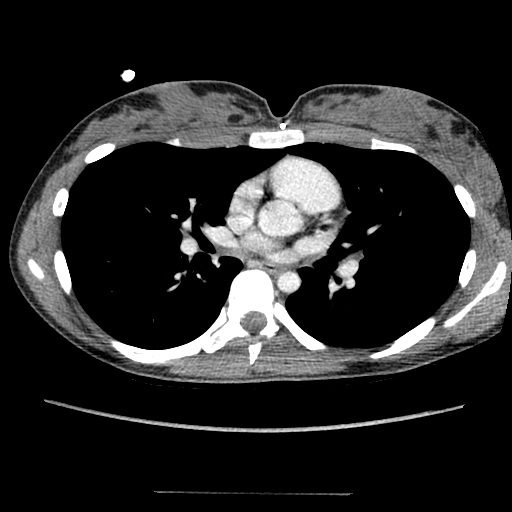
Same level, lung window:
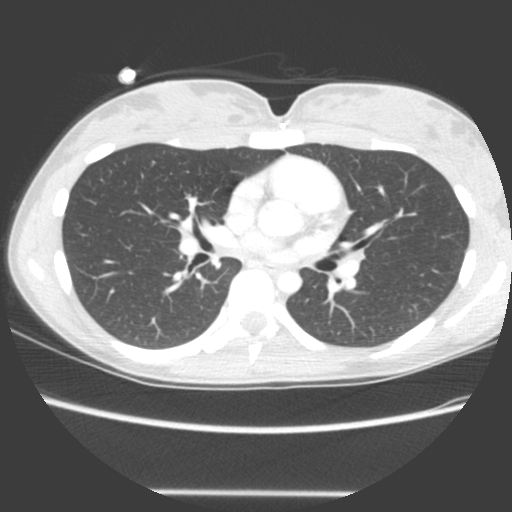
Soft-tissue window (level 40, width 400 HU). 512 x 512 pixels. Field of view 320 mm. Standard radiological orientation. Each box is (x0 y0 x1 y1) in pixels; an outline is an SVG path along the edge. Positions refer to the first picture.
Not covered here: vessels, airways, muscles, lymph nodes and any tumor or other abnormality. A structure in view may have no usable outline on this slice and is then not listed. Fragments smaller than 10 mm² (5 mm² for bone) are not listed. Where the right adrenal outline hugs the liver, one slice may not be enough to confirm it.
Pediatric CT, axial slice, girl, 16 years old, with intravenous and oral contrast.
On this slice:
- Right lung: outline M146 142L190 150L246 146L271 152V162L267 166L235 186L221 223L213 225L206 219L197 222L194 209L198 199L186 196L189 214L177 226L181 235L177 247L179 256L185 255L189 264L202 252L216 269L222 264V258H235L241 263V268L231 278L219 312L204 331L184 343L157 349L122 341L95 321L74 290L62 244L64 213L70 191L80 175L88 166L109 154Z with a hole M200 263L203 265L196 269L209 282L207 284L202 287L193 274L178 288L165 293V289L174 282L173 275L177 271L186 264L190 270Z; (200 238 213 251)
- Right breast: outline M192 80L231 83L256 93L267 103L266 120L247 126L115 135L75 154L64 151V140L68 134L106 104L150 86Z
- Heart: outline M287 157L317 162L334 176L341 193V214L334 234L320 247L294 257L272 258L243 242L230 220L231 205L236 191L245 182Z
- Spinal canal: (241 312 265 332)
- Esophagus: (260 262 284 273)
- Left lung: outline M313 143L336 144L357 150H393L424 160L449 183L469 222V242L453 288L422 321L390 341L371 347L333 345L305 331L286 307V301L302 285L300 270H315V264L332 253L331 248L352 213L342 184L326 165L310 157L284 152L291 146Z with a hole M380 221L384 224L364 238L365 229Z with a hole M341 241H355L351 249L362 247L366 256L355 276L356 287L337 292L333 298L335 305L330 311L331 304L326 301V272L334 269L335 261L345 254L339 247Z
- Left breast: outline M334 84H376L401 88L432 98L461 114L481 133L499 164L505 185L501 204L496 208L482 205L459 168L433 149L346 125L294 119V106L300 96Z
- Skeleton: (28 259 43 278); (52 188 67 215); (54 251 70 292); outline M107 143L113 144L114 146L109 153L94 161L87 162L85 160L86 156L93 149Z; outline M254 269L262 271L271 283V304H280L297 326L318 341L322 348L312 350L306 347L275 316L273 319L277 330L269 337L262 335L260 332L266 326L267 319L262 312L256 310H250L240 318L239 324L247 335L235 336L210 353L200 348L191 355L148 363L125 356L113 345V342H119L144 350H166L195 340L210 328L223 308L228 310L234 279L241 272Z; (173 139 178 144); (248 343 260 363); (250 129 303 147); outline M428 319H433L434 321L431 329L414 344L397 353L376 358L371 356L375 353L381 352L391 347L399 338Z; outline M373 139L383 142L402 144L412 148L413 151L381 147L373 148Z; outline M500 262H503L505 265V276L498 289L493 293L488 294L480 299L454 324L446 326L445 323L448 319L456 315L477 296L493 275Z; outline M457 185L463 187L470 195L474 203L475 209V214L473 216L469 215L466 212L460 202L455 191V187Z; outline M471 250H473L475 253V266L467 283L464 286H462L459 280L460 272L466 255Z
- Outer skin contour: outline M177 80L232 82L253 91L279 113L286 111L306 92L320 86L379 84L427 94L462 114L482 133L493 150L506 185L504 198L510 213L511 282L510 298L498 330L463 353L406 373L250 384L180 383L140 377L104 363L62 336L26 300L10 269V237L24 197L54 150L86 116L132 89Z